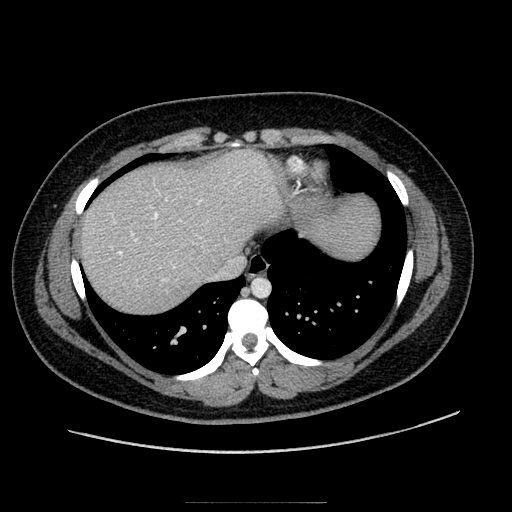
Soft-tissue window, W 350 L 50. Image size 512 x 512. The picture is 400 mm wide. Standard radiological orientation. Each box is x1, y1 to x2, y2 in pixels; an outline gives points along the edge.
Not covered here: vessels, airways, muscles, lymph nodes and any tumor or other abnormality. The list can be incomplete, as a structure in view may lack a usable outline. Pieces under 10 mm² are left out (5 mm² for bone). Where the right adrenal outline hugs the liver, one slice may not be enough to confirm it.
CT, axial slice, female aged 16, with intravenous and oral contrast.
Structures:
Spinal canal: x1=242 y1=333 x2=257 y2=348
Right lung: outline [240, 277, 243, 284, 227, 310, 221, 344, 206, 363, 184, 373, 155, 371, 128, 354, 100, 324, 86, 295, 88, 285, 103, 303, 120, 314, 157, 316, 177, 308, 205, 284, 229, 282] with a hole [181, 325, 188, 330, 178, 339, 176, 346, 169, 347, 169, 340]; outline [148, 154, 156, 155, 157, 157, 144, 161, 125, 172, 120, 174, 118, 173, 125, 166, 133, 162, 137, 158, 141, 158]
Left lung: outline [327, 144, 349, 151, 391, 185, 405, 217, 405, 253, 393, 302, 375, 330, 347, 353, 320, 359, 291, 349, 274, 332, 268, 312, 268, 299, 272, 293, 272, 282, 268, 277, 271, 265, 262, 254, 262, 246, 272, 236, 287, 230, 323, 256, 345, 264, 364, 261, 378, 246, 383, 229, 380, 205, 367, 191, 344, 191, 334, 184, 332, 162, 325, 149] with a hole [298, 312, 302, 315, 299, 320, 295, 318] with a hole [306, 315, 317, 324, 313, 326, 306, 322, 303, 319]
Heart: x1=279 y1=149 x2=329 y2=191
Esophagus: x1=246 y1=253 x2=267 y2=277
Liver: outline [242, 148, 256, 150, 267, 158, 283, 203, 279, 219, 257, 231, 239, 254, 228, 259, 191, 295, 165, 311, 132, 314, 106, 302, 90, 283, 81, 254, 84, 218, 92, 202, 114, 181, 142, 166, 197, 168]; outline [358, 196, 369, 201, 375, 212, 376, 228, 370, 244, 361, 253, 352, 256, 340, 256, 325, 250, 312, 239, 308, 231, 332, 214, 344, 202]
Skeleton: outline [73, 261, 77, 263, 81, 274, 84, 289, 84, 294, 82, 297, 78, 293, 72, 279, 71, 264]; outline [92, 180, 96, 180, 97, 183, 87, 199, 83, 209, 80, 212, 78, 212, 76, 210, 75, 205, 77, 197, 80, 192]; outline [239, 300, 253, 300, 262, 306, 267, 314, 263, 328, 270, 328, 275, 336, 293, 352, 315, 360, 317, 363, 305, 366, 293, 363, 283, 356, 267, 338, 265, 340, 268, 345, 265, 351, 253, 365, 232, 349, 232, 343, 225, 351, 221, 363, 212, 372, 193, 380, 181, 379, 181, 376, 201, 368, 216, 355, 226, 334, 232, 332, 229, 312, 233, 304] with a hole [248, 332, 254, 333, 258, 337, 255, 351, 250, 354, 246, 352, 241, 343, 242, 337]; x1=252 y1=368 x2=258 y2=374; outline [389, 172, 397, 177, 403, 184, 407, 194, 406, 203, 402, 202, 390, 182, 388, 177]; outline [409, 252, 411, 252, 413, 259, 411, 275, 405, 293, 401, 300, 398, 302, 398, 284, 400, 281, 406, 257]
Outer skin contour: outline [253, 92, 321, 92, 356, 100, 398, 122, 436, 158, 459, 191, 473, 235, 471, 286, 451, 337, 423, 370, 392, 389, 325, 413, 265, 423, 197, 425, 170, 421, 125, 409, 68, 383, 49, 369, 33, 349, 18, 318, 12, 293, 12, 254, 16, 237, 39, 187, 75, 143, 99, 125, 125, 112, 171, 100]